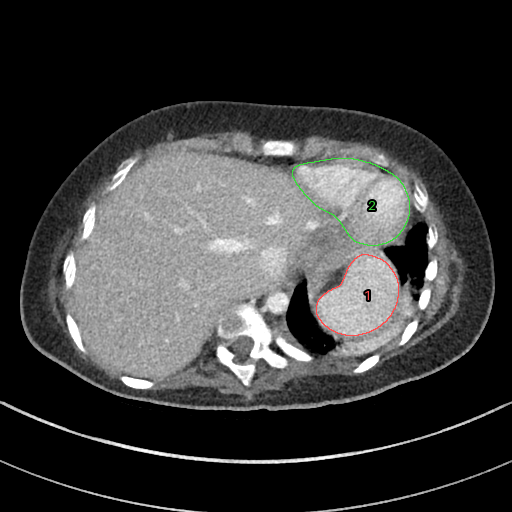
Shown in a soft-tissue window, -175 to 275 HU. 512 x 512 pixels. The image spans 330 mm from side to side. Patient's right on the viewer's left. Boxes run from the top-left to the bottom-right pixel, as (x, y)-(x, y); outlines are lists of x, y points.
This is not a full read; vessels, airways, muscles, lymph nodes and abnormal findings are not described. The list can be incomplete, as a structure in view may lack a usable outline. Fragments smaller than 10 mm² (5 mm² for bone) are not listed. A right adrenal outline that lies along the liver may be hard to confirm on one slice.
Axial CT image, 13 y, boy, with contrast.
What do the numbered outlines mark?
1: spleen
2: heart
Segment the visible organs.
[{"structure": "spinal canal", "location": ["outline (240, 336) (246, 336) (250, 338) (253, 342) (251, 350) (245, 354) (236, 353) (231, 346) (232, 341)"]},
{"structure": "left lung", "location": ["outline (299, 284) (305, 285) (309, 310) (317, 325) (333, 340) (332, 347) (325, 353) (316, 353) (311, 351) (292, 333) (288, 326) (286, 320) (288, 307) (292, 294)", "outline (418, 223) (424, 224) (427, 230) (425, 237) (427, 264) (424, 270) (422, 283) (421, 285) (416, 286) (408, 280) (404, 281) (400, 278) (396, 267) (388, 257) (386, 251) (392, 246) (400, 245) (411, 228)"]},
{"structure": "heart", "location": ["outline (331, 158) (370, 162) (400, 180) (409, 199) (409, 215) (395, 238) (378, 245) (356, 242) (332, 214) (316, 206) (303, 193) (292, 176) (293, 168)"]},
{"structure": "liver", "location": ["outline (184, 153) (221, 156) (278, 170) (330, 220) (297, 245) (291, 272) (284, 279) (240, 293) (226, 301) (217, 311) (203, 345) (186, 364) (159, 376) (124, 373) (107, 365) (91, 351) (76, 323) (72, 300) (80, 254) (100, 207) (136, 168) (159, 157)"]},
{"structure": "spleen", "location": ["outline (361, 254) (375, 256) (389, 265) (397, 278) (398, 297) (391, 315) (380, 326) (366, 333) (345, 335) (329, 329) (321, 322) (316, 314) (316, 304) (324, 293) (341, 283) (350, 263)"]},
{"structure": "stomach", "location": ["outline (308, 242) (321, 244) (327, 249) (328, 252) (327, 263) (321, 270) (313, 274) (306, 274) (300, 271) (297, 268) (294, 260) (295, 253) (298, 247)"]},
{"structure": "bones", "location": ["outline (68, 256) (73, 256) (75, 264) (75, 275) (73, 282) (70, 286) (68, 286) (66, 283) (64, 270) (64, 263)", "outline (69, 315) (75, 322) (78, 329) (83, 350) (78, 347) (68, 328) (67, 317)", "outline (91, 208) (94, 208) (93, 227) (89, 235) (85, 238) (83, 237) (84, 216) (87, 211)", "outline (132, 161) (133, 163) (125, 174) (124, 178) (115, 187) (111, 189) (111, 187) (121, 177) (119, 175) (115, 178) (115, 175) (119, 171) (124, 169)", "outline (124, 376) (145, 380) (152, 384) (147, 388) (131, 387) (122, 380)", "outline (219, 346) (223, 346) (233, 355) (231, 361) (234, 364) (242, 366) (251, 364) (253, 365) (253, 372) (246, 385) (242, 379) (229, 366) (220, 360) (217, 355) (217, 350)", "outline (244, 305) (251, 306) (260, 316) (270, 333) (270, 340) (267, 344) (267, 347) (274, 354) (285, 360) (286, 364) (284, 366) (273, 366) (262, 357) (253, 358) (250, 355) (254, 346) (253, 338) (246, 334) (237, 335) (246, 327) (245, 321) (237, 313) (237, 311)", "outline (268, 142) (289, 143) (292, 145) (292, 150) (290, 153) (283, 154) (266, 153) (264, 146)", "outline (279, 337) (283, 339) (286, 343) (308, 355) (310, 359) (307, 361) (298, 360) (289, 355) (277, 343) (276, 340)", "(355, 355)-(378, 372)", "(400, 321)-(417, 344)", "(414, 187)-(426, 206)", "(419, 289)-(429, 309)", "(426, 260)-(437, 280)", "(428, 229)-(437, 247)"]},
{"structure": "skin surface", "location": ["outline (198, 100) (328, 106) (370, 112) (407, 124) (437, 144) (473, 194) (485, 220) (493, 254) (493, 302) (487, 321) (473, 345) (457, 360) (427, 377) (360, 401) (312, 409) (245, 412) (182, 409) (118, 397) (80, 379) (37, 350) (22, 325) (20, 288) (32, 234) (51, 197) (77, 164) (125, 123) (157, 108)"]}]